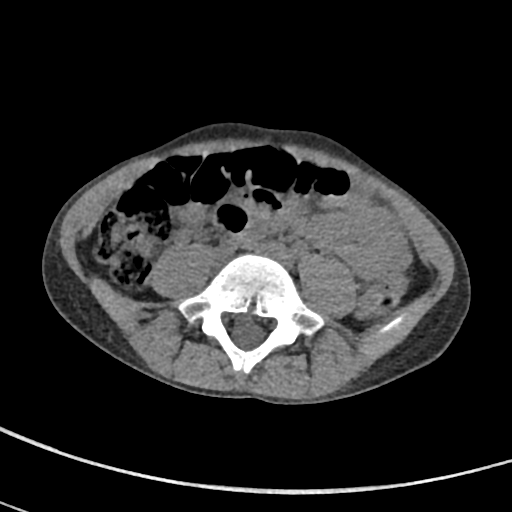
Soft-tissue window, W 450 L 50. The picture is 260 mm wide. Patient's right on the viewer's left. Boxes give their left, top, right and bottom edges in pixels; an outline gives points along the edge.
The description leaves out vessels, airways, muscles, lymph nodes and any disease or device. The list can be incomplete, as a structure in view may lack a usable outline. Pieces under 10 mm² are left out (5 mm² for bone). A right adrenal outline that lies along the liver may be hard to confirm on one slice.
Transverse CT slice, boy, 8 years old.
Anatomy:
The small bowel is at outline (267, 143) (279, 145) (298, 158) (342, 168) (375, 188) (391, 205) (408, 234) (414, 256) (410, 267) (405, 271) (388, 270) (364, 283) (341, 258) (302, 240) (267, 240) (246, 250) (199, 241) (174, 245) (175, 219) (169, 203) (155, 187) (136, 178) (173, 153) (223, 151). Large bowel: outline (133, 181) (145, 184) (160, 194) (173, 221) (171, 237) (155, 264) (149, 283) (137, 292) (130, 292) (108, 279) (108, 266) (95, 261) (91, 255) (100, 218) (115, 196); outline (388, 272) (399, 272) (405, 276) (409, 282) (407, 293) (398, 306) (390, 313) (370, 321) (356, 320) (353, 316) (353, 312) (359, 294) (372, 281). The bone is at outline (246, 255) (268, 258) (279, 264) (291, 279) (301, 302) (323, 321) (310, 334) (300, 332) (291, 343) (272, 348) (248, 372) (242, 368) (234, 369) (220, 342) (202, 329) (202, 316) (190, 322) (179, 308) (187, 299) (202, 293) (230, 262) with a hole (224, 310) (240, 311) (248, 316) (274, 317) (278, 324) (259, 347) (244, 352) (232, 343) (221, 323) (220, 313); left=382, top=317, right=401, bottom=331. The body surface (skin) is at outline (217, 122) (301, 129) (332, 138) (408, 191) (444, 224) (465, 260) (469, 276) (469, 304) (458, 332) (438, 358) (390, 383) (333, 401) (279, 404) (215, 397) (173, 387) (133, 369) (94, 345) (60, 315) (46, 291) (42, 258) (50, 227) (67, 200) (87, 182) (119, 162) (156, 148) (194, 128).